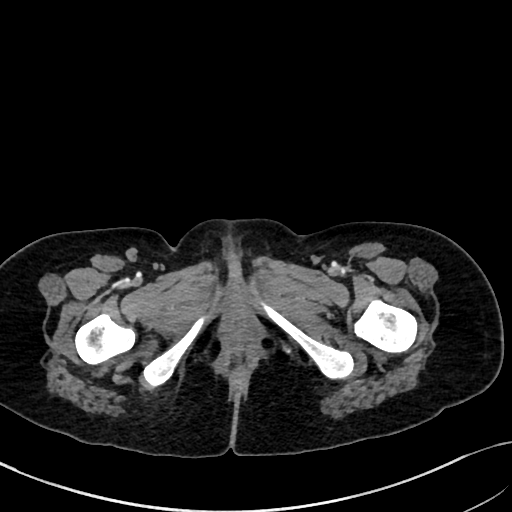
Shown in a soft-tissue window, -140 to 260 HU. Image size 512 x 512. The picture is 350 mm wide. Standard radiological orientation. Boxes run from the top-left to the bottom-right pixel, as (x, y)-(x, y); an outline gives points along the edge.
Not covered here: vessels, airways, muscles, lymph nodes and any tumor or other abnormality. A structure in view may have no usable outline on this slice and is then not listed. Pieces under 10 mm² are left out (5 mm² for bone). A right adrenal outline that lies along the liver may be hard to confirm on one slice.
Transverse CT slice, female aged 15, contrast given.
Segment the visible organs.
The right proximal femur is at (75, 314)-(134, 364). Left proximal femur: (354, 300)-(417, 351). The other bones are at outline (201, 318) (203, 319) (203, 321) (197, 333) (179, 357) (179, 359) (173, 367) (170, 376) (163, 382) (157, 385) (152, 385) (145, 378) (144, 369) (150, 363) (173, 347); outline (265, 305) (277, 312) (313, 340) (335, 350) (347, 352) (353, 361) (351, 371) (342, 377) (327, 376) (306, 350) (269, 316) (264, 308). The skin surface is at outline (244, 218) (274, 220) (303, 234) (350, 222) (399, 222) (422, 226) (446, 236) (479, 266) (497, 300) (503, 326) (503, 359) (497, 376) (479, 394) (409, 429) (330, 449) (291, 455) (148, 455) (103, 444) (82, 443) (1, 408) (0, 263) (3, 260) (40, 238) (60, 232) (133, 226) (152, 230) (167, 240) (175, 241) (204, 221).